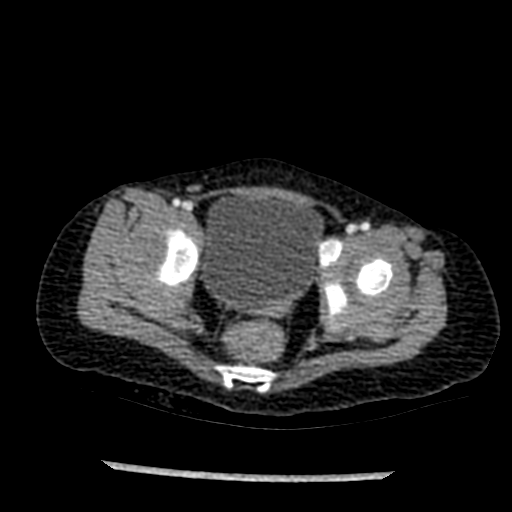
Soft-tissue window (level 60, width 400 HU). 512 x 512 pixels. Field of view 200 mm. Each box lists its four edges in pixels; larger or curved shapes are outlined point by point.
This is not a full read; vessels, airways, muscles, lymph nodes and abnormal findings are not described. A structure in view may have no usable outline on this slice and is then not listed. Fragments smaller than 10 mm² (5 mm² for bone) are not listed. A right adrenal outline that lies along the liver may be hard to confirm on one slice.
Axial CT, female aged 2, with intravenous and oral contrast.
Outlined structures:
Bladder: outline (247, 194) (271, 196) (312, 208) (320, 215) (323, 229) (315, 248) (313, 278) (300, 294) (260, 307) (233, 308) (212, 297) (202, 280) (207, 214) (210, 205) (218, 198). Rectum at outline (256, 318) (273, 320) (284, 328) (287, 335) (285, 346) (280, 355) (268, 363) (240, 361) (226, 351) (220, 339) (223, 330) (230, 324). Head of the left femur at outline (379, 259) (384, 260) (390, 266) (392, 271) (391, 277) (387, 286) (382, 291) (376, 293) (366, 293) (358, 285) (358, 276) (360, 270) (364, 266). Remaining bones: outline (178, 231) (180, 231) (186, 238) (189, 238) (195, 246) (197, 252) (197, 262) (195, 268) (187, 278) (171, 285) (161, 280) (160, 277) (162, 266) (167, 258) (170, 240); outline (218, 366) (253, 367) (271, 372) (274, 374) (274, 376) (267, 381) (245, 381) (238, 377) (233, 377) (231, 379) (231, 386) (228, 387) (225, 384) (222, 372) (217, 369); left=258, top=384, right=269, bottom=391; left=319, top=240, right=341, bottom=265; left=325, top=285, right=346, bottom=313. The body surface (skin) is at outline (248, 158) (281, 160) (326, 176) (419, 222) (446, 230) (465, 242) (489, 279) (499, 316) (495, 343) (483, 368) (464, 383) (419, 399) (383, 401) (291, 417) (258, 417) (222, 411) (192, 397) (175, 397) (137, 379) (112, 375) (99, 377) (61, 363) (47, 349) (40, 335) (36, 321) (36, 294) (48, 253) (66, 223) (91, 200) (123, 184).